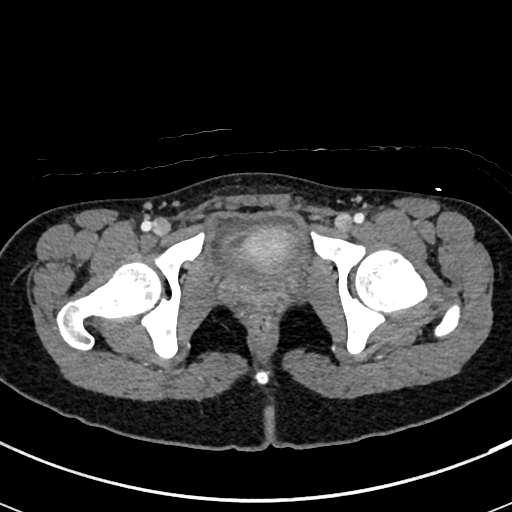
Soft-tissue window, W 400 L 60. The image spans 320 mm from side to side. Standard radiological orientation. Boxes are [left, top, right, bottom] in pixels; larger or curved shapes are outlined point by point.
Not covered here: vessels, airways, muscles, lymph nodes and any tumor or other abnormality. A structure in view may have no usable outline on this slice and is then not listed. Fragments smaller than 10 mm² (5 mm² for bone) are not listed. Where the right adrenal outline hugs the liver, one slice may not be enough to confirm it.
Transverse CT slice, 16-year-old girl, contrast given.
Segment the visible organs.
Right proximal femur at outline 129,262 145,263 159,276 162,288 156,305 147,312 128,317 87,317 83,320 83,326 94,338 92,349 80,351 68,345 56,324 56,316 61,307 104,284 118,267. Urinary bladder: outline 268,210 288,210 298,213 306,223 310,240 297,245 294,234 283,227 257,226 228,243 246,263 257,270 257,274 252,277 240,277 214,269 204,255 206,216 216,211 255,213. The uterus and cervix are at outline 263,226 281,228 293,235 292,299 289,303 280,305 255,303 228,305 217,296 220,283 229,276 251,279 259,273 256,267 243,259 234,246 245,234. Rectum: outline 254,312 265,312 269,316 271,337 269,342 263,346 258,346 254,342 252,336 250,316. The left femoral head is at outline 378,250 392,250 408,260 426,288 427,292 421,301 399,311 386,312 368,306 360,298 355,285 356,273 362,261; outline 453,304 457,304 460,309 457,327 450,333 438,336 435,332 435,329 442,322 444,316. Other bones: outline 200,233 203,233 204,237 199,253 192,260 183,261 177,274 177,282 180,288 176,320 177,350 171,357 163,358 154,349 152,338 141,322 142,318 160,300 163,298 169,300 172,296 170,284 155,261 174,244; [256, 372, 267, 383]; outline 312,232 321,236 342,239 360,245 365,249 363,256 350,268 347,274 347,290 350,296 362,305 378,311 384,317 384,320 369,334 363,349 356,354 350,353 347,349 348,328 339,295 338,268 333,260 325,259 317,253 311,235. The outer skin contour is at outline 237,172 286,174 345,188 437,194 470,202 489,213 511,233 510,385 432,423 346,445 316,449 206,451 121,437 57,414 1,384 0,249 23,225 42,212 67,204 155,196.